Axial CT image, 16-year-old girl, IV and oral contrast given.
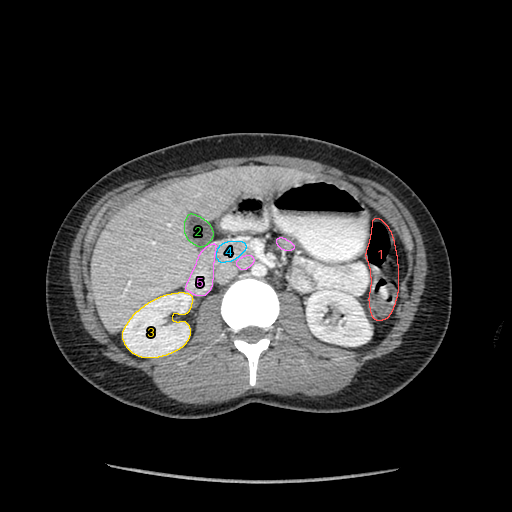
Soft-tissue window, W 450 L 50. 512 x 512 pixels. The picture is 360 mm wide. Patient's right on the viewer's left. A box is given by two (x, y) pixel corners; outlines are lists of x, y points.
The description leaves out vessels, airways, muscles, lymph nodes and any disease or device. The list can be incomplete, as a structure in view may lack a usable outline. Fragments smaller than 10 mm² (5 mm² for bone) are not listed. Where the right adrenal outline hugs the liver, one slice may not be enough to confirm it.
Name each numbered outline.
1: large intestine
2: gallbladder
3: right kidney
4: pancreas
5: duodenum
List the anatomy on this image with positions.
Liver at outline (231, 166) (281, 167) (314, 176) (297, 179) (265, 194) (240, 193) (211, 220) (188, 213) (181, 222) (181, 231) (197, 253) (186, 280) (179, 287) (144, 302) (128, 315) (120, 329) (110, 333) (98, 311) (91, 284) (94, 248) (107, 223) (126, 205) (152, 190); 68.0 cm². Right kidney: outline (178, 292) (188, 293) (193, 299) (187, 313) (174, 313) (172, 316) (174, 321) (185, 321) (189, 325) (190, 335) (186, 343) (179, 349) (158, 357) (141, 357) (132, 353) (122, 339) (122, 331) (132, 315) (148, 302) (163, 295); 16.6 cm². Gallbladder: (184, 213)-(213, 247); 3.7 cm². Duodenum at (185, 243)-(216, 295); (236, 255)-(254, 269); (276, 237)-(294, 250); 7.1 cm². Pancreas: (216, 241)-(246, 262); 2.6 cm². Stomach at outline (310, 180) (339, 184) (350, 190) (365, 206) (369, 230) (365, 247) (358, 257) (339, 263) (318, 260) (274, 225) (262, 232) (225, 232) (219, 228) (219, 219) (239, 197) (267, 198) (292, 184); 39.1 cm². Spinal canal at (237, 327)-(264, 342). The small intestine is at (286, 254)-(368, 295); 11.6 cm². Left kidney: outline (317, 290) (338, 290) (355, 298) (361, 305) (371, 326) (371, 337) (361, 345) (344, 346) (323, 341) (315, 336) (307, 323) (306, 304) (309, 297); 14.7 cm². Large intestine at outline (374, 218) (381, 219) (391, 231) (398, 264) (397, 297) (391, 313) (382, 320) (376, 320) (372, 317) (368, 300) (371, 278) (365, 253); 12.9 cm². Bones: (221, 280)-(279, 331); outline (263, 338) (267, 338) (269, 340) (269, 344) (258, 358) (257, 369) (255, 373) (256, 379) (255, 383) (252, 385) (250, 384) (247, 358) (235, 346) (234, 342) (235, 340) (243, 340) (248, 343) (255, 343). Skin surface: outline (236, 132) (304, 136) (352, 150) (402, 180) (433, 218) (449, 259) (449, 320) (442, 341) (429, 362) (391, 396) (367, 407) (335, 413) (249, 403) (209, 417) (168, 417) (128, 405) (102, 392) (81, 376) (60, 351) (48, 321) (46, 271) (56, 234) (78, 199) (104, 175) (134, 158) (187, 140).